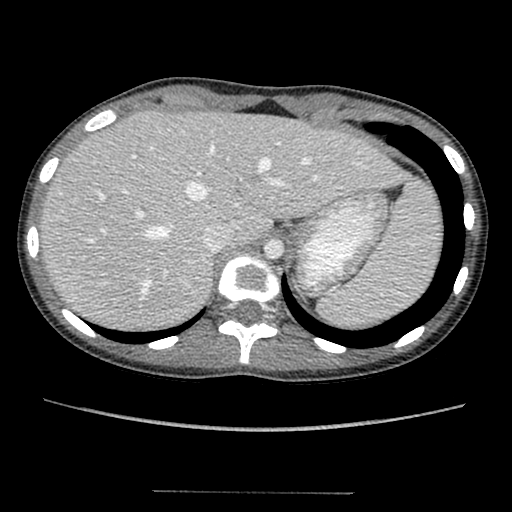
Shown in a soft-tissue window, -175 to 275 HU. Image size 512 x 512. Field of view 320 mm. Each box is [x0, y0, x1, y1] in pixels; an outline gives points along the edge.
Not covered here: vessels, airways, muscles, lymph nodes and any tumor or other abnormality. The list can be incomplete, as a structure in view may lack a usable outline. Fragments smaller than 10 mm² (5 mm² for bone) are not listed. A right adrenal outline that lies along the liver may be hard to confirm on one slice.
Pediatric CT, axial slice, girl, 16 years old, with intravenous and oral contrast.
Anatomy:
Liver: outline 141,112 251,113 288,118 362,140 410,177 393,186 352,191 305,215 278,217 255,241 221,248 213,256 207,297 184,321 153,330 113,328 74,310 54,288 42,258 42,216 54,178 68,156 96,133
Right lung: outline 182,326 183,327 180,330 173,334 166,335 164,337 153,339 150,341 141,341 138,343 129,343 126,341 112,339 110,337 103,335 99,331 99,329 105,329 112,330 114,332 144,334 147,332 160,332 163,330 169,330 172,328
Spinal canal: [234, 299, 262, 324]
Left lung: outline 372,123 391,125 394,129 408,126 420,132 443,153 461,187 463,252 449,294 428,319 392,341 369,347 351,347 307,329 290,310 284,296 284,283 297,305 320,324 347,332 369,330 411,308 430,289 442,259 446,229 442,202 427,171 388,141 394,132 392,129 373,131 368,128
Stomach: outline 368,191 382,192 387,202 387,218 377,243 344,283 323,295 306,295 296,277 296,251 290,236 291,228 331,204
Left adrenal gland: outline 292,272 296,284 305,298 306,302 301,297 293,283
Spleen: outline 412,178 419,178 430,188 441,220 439,253 427,286 411,304 374,324 348,327 325,320 316,311 316,301 342,287 368,260 388,225 398,196
Skeleton: [27, 226, 38, 257]; outline 55,157 58,159 58,163 54,172 47,181 42,182 40,180 40,173 42,168 49,160; outline 64,309 71,312 86,324 92,330 94,335 89,336 73,326 64,317 62,313 62,310; outline 107,110 110,110 115,115 115,119 113,121 91,131 85,128 85,125 89,120 99,113; [149, 336, 178, 349]; outline 245,255 264,263 270,270 270,273 277,279 278,291 273,297 262,303 266,307 263,308 257,300 251,298 245,298 234,302 222,294 218,289 221,274 226,264 234,258 with a hole 250,263 263,268 268,273 265,282 266,290 264,292 259,290 239,288 235,285 235,270 240,266; outline 229,320 238,322 245,327 249,327 254,324 259,325 261,323 265,323 269,326 274,327 277,331 272,336 260,337 255,340 249,351 248,362 243,363 240,361 241,354 239,340 234,335 222,333 218,329 223,323; outline 315,338 320,338 337,344 345,348 345,350 340,353 328,352 322,349 315,342; outline 422,326 424,330 421,335 416,339 402,346 395,346 404,335; outline 444,146 449,146 459,154 464,165 464,170 461,173 457,172 452,166 444,151; [454, 267, 468, 293]; [464, 203, 474, 229]
Outer skin contour: outline 175,76 256,86 342,86 397,100 440,124 469,157 483,191 488,216 481,277 471,302 453,328 427,353 383,373 347,381 309,384 246,375 190,381 149,377 118,369 66,340 34,303 18,260 18,220 30,173 47,146 84,112 140,84